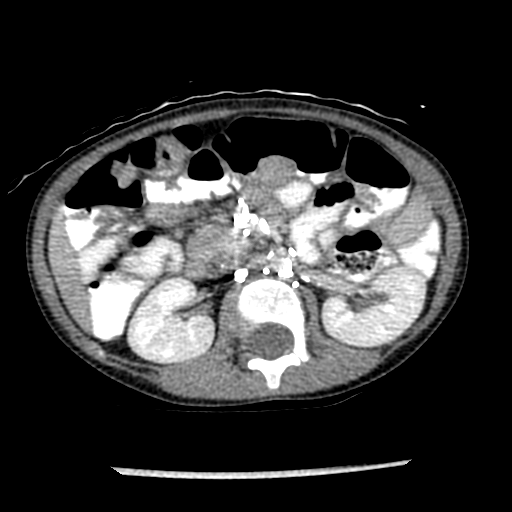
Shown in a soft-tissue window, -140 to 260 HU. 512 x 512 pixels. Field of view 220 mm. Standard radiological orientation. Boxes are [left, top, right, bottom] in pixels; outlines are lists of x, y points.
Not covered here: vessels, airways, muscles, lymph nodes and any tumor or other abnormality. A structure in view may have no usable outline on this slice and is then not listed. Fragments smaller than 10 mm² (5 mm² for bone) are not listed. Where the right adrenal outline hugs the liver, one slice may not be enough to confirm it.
CT, axial slice, 4-year-old boy, with intravenous and oral contrast.
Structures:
[{"structure": "liver", "location": ["outline 60,203 63,210 67,238 77,262 89,303 92,324 91,334 75,319 68,309 56,285 50,267 47,251 48,240 50,228"], "area": "area 4.9 cm²"},
{"structure": "large bowel", "location": ["outline 242,110 286,111 343,122 371,134 390,148 412,177 410,191 399,213 384,232 388,247 399,261 375,269 361,283 326,270 323,267 324,256 343,232 344,215 360,190 342,171 305,173 289,159 277,156 264,157 254,174 242,180 241,189 236,193 185,202 145,201 110,223 87,248 79,250 74,246 63,198 96,157 128,139 163,126", "outline 119,250 125,250 125,253 117,264 118,269 127,276 142,280 144,284 131,302 120,334 113,339 105,339 95,333 88,284 100,275 100,268 108,257"], "area": "area 55.3 cm²"},
{"structure": "small bowel", "location": ["outline 147,205 207,208 203,215 191,221 177,223 171,230 171,234 181,242 183,248 184,263 180,270 177,273 163,272 152,277 126,271 121,265 130,249 121,246 104,256 97,273 87,282 77,254 91,249 109,229", "outline 265,159 285,160 297,172 307,176 339,173 358,191 342,210 340,232 321,252 317,265 297,260 298,253 287,237 288,216 263,215 253,210 242,196 246,180 256,176", "outline 435,215 437,215 438,217 440,227 440,249 433,275 428,279 426,272 422,268 403,263 401,257 394,251 394,249 409,246 420,240 428,230"], "area": "area 24.6 cm²"},
{"structure": "right kidney", "location": ["outline 168,278 185,279 193,284 196,292 192,299 174,311 177,317 181,321 198,316 208,317 214,325 214,337 209,349 200,355 183,361 161,363 137,354 126,339 126,329 142,300"], "area": "area 9.5 cm²"},
{"structure": "duodenum", "location": ["[184, 253, 247, 277]"], "area": "area 1.9 cm²"},
{"structure": "pancreas", "location": ["[188, 225, 248, 257]"], "area": "area 2.9 cm²"},
{"structure": "vertebral canal", "location": ["[250, 324, 294, 357]"]},
{"structure": "left kidney", "location": ["outline 398,266 417,270 425,282 422,307 401,333 382,344 362,347 342,342 326,331 322,321 322,308 327,298 339,295 355,310 374,306 382,297 368,291 366,285 381,272"], "area": "area 9.7 cm²"},
{"structure": "bone", "location": ["outline 265,278 277,280 295,293 302,311 305,352 308,356 307,360 301,361 299,365 287,366 281,373 279,384 275,388 268,386 265,376 258,369 251,369 247,364 254,358 271,361 290,354 294,347 294,335 287,326 278,322 253,323 246,319 238,309 242,289 253,281"]},
{"structure": "body surface (skin)", "location": ["outline 241,93 293,97 358,112 393,127 431,153 451,177 465,213 468,231 465,278 453,306 429,338 400,365 371,383 332,397 307,401 233,407 167,403 98,371 75,354 52,330 30,284 26,262 28,219 36,195 49,174 82,148 158,108"]}]